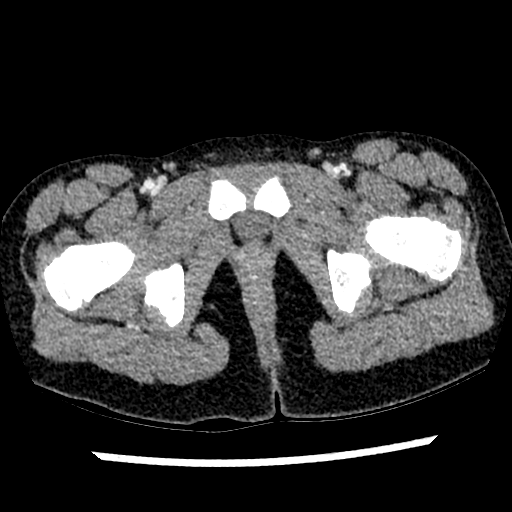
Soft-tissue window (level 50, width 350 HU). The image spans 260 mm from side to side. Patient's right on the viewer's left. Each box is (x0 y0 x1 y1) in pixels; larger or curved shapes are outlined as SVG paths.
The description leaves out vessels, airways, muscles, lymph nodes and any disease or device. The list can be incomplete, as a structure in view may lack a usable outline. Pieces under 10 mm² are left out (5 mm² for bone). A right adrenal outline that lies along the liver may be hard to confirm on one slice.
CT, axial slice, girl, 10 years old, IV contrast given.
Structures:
Bladder: (233 212 270 243). Rectum at (244 264 268 293). Uterus with cervix at (240 244 269 263). The upper right femur is at outline M110 243H120L132 255L127 271L95 292L88 301L82 300L75 309L68 310L57 303L46 285V269L72 246Z. Upper left femur: outline M421 216L442 223L454 230L459 237L457 263L453 271L443 279H432L405 264L385 257L377 252L366 238V228L373 220Z. Remaining bones: (144 264 184 326); (208 180 246 220); (253 177 290 216); (327 250 370 312). The body surface (skin) is at outline M368 131L418 133L456 148L486 179L510 227V300L491 353L477 373L423 399L358 417L328 421L278 417L261 423L220 420L189 425L146 421L113 413L54 393L32 377L18 349L1 300L0 240L1 215L36 176L78 158L102 154L156 156L212 138L283 134L326 140Z.